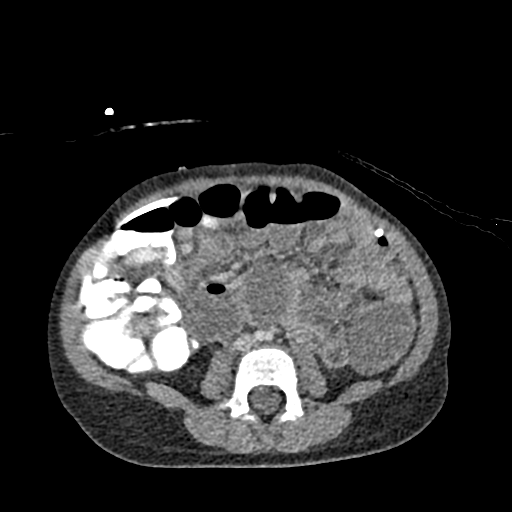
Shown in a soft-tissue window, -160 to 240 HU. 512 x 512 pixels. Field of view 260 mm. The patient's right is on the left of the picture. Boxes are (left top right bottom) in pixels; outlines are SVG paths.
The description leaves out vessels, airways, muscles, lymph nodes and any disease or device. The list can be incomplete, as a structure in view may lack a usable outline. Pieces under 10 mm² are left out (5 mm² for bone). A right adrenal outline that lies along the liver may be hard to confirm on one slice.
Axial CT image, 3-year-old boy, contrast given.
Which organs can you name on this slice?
Small bowel and large bowel.
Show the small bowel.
Outline M247 182L314 186L348 200L388 236L405 269L412 302L381 297L364 303L348 323L345 333L348 358L337 368L325 364L314 351L280 326L267 329L245 326L234 335L206 344L200 342L180 320L162 323L149 314L109 313L88 320L77 331L74 329L72 314L78 287L102 244L131 210L162 196L191 193L204 215L227 222L239 211Z; area 100.5 cm².
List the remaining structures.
Large bowel: outline M122 313L148 316L163 325L179 322L199 342L201 350L183 367L161 374L133 373L109 365L87 349L79 333L95 319Z; (196 181 242 220); outline M376 299L411 305L415 315L416 330L411 346L398 363L383 373L368 376L356 372L350 364L347 330L354 315L367 303Z; area 28.4 cm²
Bone: outline M264 348L281 350L291 359L293 364L296 378L295 390L300 401L302 414L292 420L286 419L283 421L281 419L287 411L285 408L287 398L286 393L274 384L260 383L251 387L246 395L248 410L244 414L233 417L231 415L232 409L226 405L233 397L236 377L243 357L254 350Z
Body surface (skin): outline M253 161L309 163L326 168L384 207L419 241L441 278L449 307L447 390L443 403L430 423L407 441L384 451L340 461L293 467L193 468L152 467L121 459L100 447L85 433L56 392L47 351L48 311L56 280L70 253L89 228L117 198L137 183L183 167Z